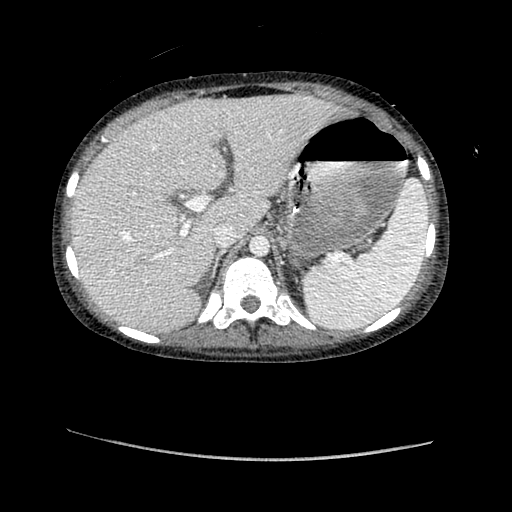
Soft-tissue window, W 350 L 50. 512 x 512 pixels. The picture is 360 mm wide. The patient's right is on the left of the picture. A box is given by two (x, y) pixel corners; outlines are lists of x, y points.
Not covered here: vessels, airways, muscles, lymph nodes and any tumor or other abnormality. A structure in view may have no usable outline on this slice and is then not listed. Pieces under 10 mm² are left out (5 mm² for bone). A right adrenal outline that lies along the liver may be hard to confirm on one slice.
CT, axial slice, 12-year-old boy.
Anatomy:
| Organ or tissue | Where |
|---|---|
| Spinal canal | (240, 295)-(260, 311) |
| Liver | outline (288, 93) (306, 94) (360, 111) (315, 128) (295, 152) (281, 187) (270, 199) (264, 216) (230, 246) (215, 250) (194, 288) (201, 299) (196, 317) (177, 329) (150, 332) (127, 325) (98, 305) (82, 278) (72, 238) (74, 197) (93, 157) (132, 123) (188, 100); 187.4 cm² |
| Spleen | outline (410, 177) (417, 178) (423, 186) (427, 221) (422, 260) (408, 291) (389, 310) (358, 327) (327, 329) (317, 325) (310, 319) (304, 304) (304, 275) (320, 262) (351, 259) (368, 249) (384, 232) (406, 179); 47.6 cm² |
| Stomach | outline (355, 115) (371, 118) (407, 148) (407, 166) (400, 191) (386, 217) (356, 244) (312, 258) (294, 260) (287, 253) (284, 238) (285, 189) (292, 162) (317, 131) (334, 121); 65.4 cm² |
| Right adrenal gland | outline (219, 249) (223, 253) (220, 257) (212, 279) (208, 285) (202, 287) (201, 284) (208, 274) (215, 260) (217, 251); 1.2 cm² |
| Bones | (66, 173)-(78, 195); (66, 247)-(78, 276); outline (123, 326) (130, 327) (152, 335) (157, 338) (158, 341) (147, 342) (131, 337) (120, 330) (120, 328); outline (246, 258) (260, 261) (265, 265) (277, 289) (275, 300) (277, 301) (281, 295) (286, 295) (294, 307) (313, 325) (312, 329) (291, 318) (283, 325) (267, 316) (254, 319) (238, 318) (222, 328) (214, 324) (213, 317) (205, 321) (199, 320) (212, 293) (218, 294) (221, 305) (224, 305) (223, 287) (226, 272) (234, 262) with a hole (249, 293) (256, 295) (261, 301) (260, 306) (253, 313) (248, 313) (239, 304) (241, 298); outline (396, 308) (399, 309) (399, 312) (391, 321) (377, 329) (370, 331) (366, 330) (367, 327) (383, 315); (418, 158)-(429, 179); (425, 224)-(435, 255) |
| Skin surface | outline (270, 70) (328, 74) (360, 84) (391, 104) (425, 142) (441, 175) (449, 216) (445, 278) (430, 309) (408, 329) (367, 349) (293, 363) (162, 357) (130, 349) (89, 329) (64, 301) (52, 261) (52, 219) (56, 195) (66, 165) (81, 140) (110, 109) (150, 86) (191, 76) |